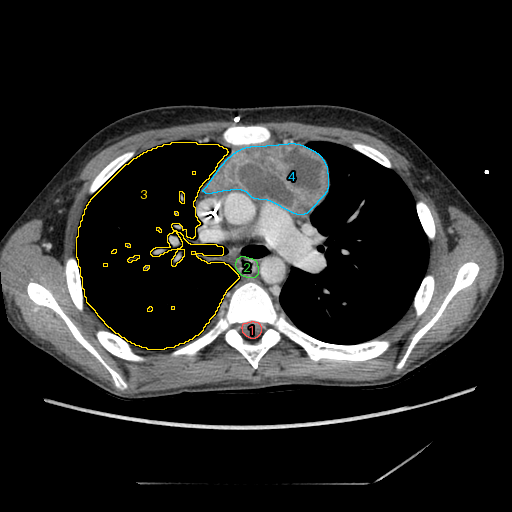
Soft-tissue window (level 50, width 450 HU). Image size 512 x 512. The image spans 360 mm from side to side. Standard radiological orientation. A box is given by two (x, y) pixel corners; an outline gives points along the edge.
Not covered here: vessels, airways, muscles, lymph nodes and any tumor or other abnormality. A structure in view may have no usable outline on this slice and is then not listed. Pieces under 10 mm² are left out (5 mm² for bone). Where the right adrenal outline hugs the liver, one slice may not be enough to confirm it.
Axial CT image, 14 y, male, with intravenous and oral contrast.
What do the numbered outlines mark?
1: spinal canal
2: esophagus
3: right lung
4: thymus
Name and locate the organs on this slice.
- Spinal canal: outline (251, 321) (258, 322) (261, 326) (261, 332) (255, 338) (250, 338) (246, 336) (242, 332) (241, 328) (243, 323)
- Right lung: outline (171, 142) (218, 144) (227, 149) (227, 154) (199, 188) (193, 202) (200, 222) (195, 228) (195, 236) (187, 237) (186, 230) (182, 230) (178, 223) (171, 226) (191, 244) (222, 246) (222, 255) (196, 255) (208, 263) (228, 264) (239, 278) (226, 291) (215, 314) (198, 335) (174, 347) (147, 349) (115, 333) (86, 302) (76, 257) (76, 237) (90, 199) (133, 158) with a hole (174, 231) (182, 245) (153, 256) (150, 252) (154, 248) (170, 246) (167, 236) with a hole (178, 249) (183, 249) (184, 255) (173, 266) (171, 260); 111.9 cm²
- Left lung: outline (315, 142) (344, 146) (394, 172) (413, 199) (417, 219) (427, 240) (427, 266) (405, 312) (378, 335) (357, 343) (331, 343) (303, 331) (280, 302) (280, 293) (293, 268) (315, 275) (328, 267) (326, 251) (330, 247) (327, 244) (330, 234) (320, 232) (311, 216) (328, 197) (332, 179) (327, 159) (312, 145) with a hole (364, 198) (366, 202) (358, 216) (346, 224) (344, 222) with a hole (341, 247) (348, 249) (350, 254) (343, 256) (339, 252) with a hole (323, 285) (331, 292) (328, 296) (321, 293); 90.5 cm²
- Thymus: outline (288, 143) (300, 144) (315, 151) (327, 166) (327, 191) (307, 213) (293, 213) (269, 200) (253, 198) (240, 189) (212, 193) (202, 191) (218, 168) (236, 151) (250, 146); 29.4 cm²
- Esophagus: outline (240, 256) (245, 256) (256, 260) (258, 266) (258, 274) (255, 277) (246, 277) (241, 275) (237, 271) (235, 267) (235, 262) (236, 259); 2.1 cm²
- Bones: outline (31, 282) (39, 284) (50, 292) (61, 310) (76, 327) (82, 337) (98, 353) (103, 361) (119, 375) (126, 385) (125, 388) (118, 389) (114, 386) (112, 382) (113, 377) (108, 369) (74, 337) (65, 321) (57, 312) (47, 306) (38, 305) (30, 298) (27, 292) (27, 287); outline (69, 260) (75, 261) (79, 274) (82, 296) (80, 309) (73, 302) (67, 286) (65, 270); outline (128, 153) (132, 153) (131, 156) (120, 165) (95, 190) (91, 191) (90, 188) (94, 180) (102, 170) (117, 158); outline (101, 331) (108, 332) (119, 337) (128, 345) (130, 351) (140, 359) (125, 359) (107, 350) (100, 343) (97, 336) (97, 334); outline (248, 283) (257, 285) (267, 294) (276, 315) (276, 321) (282, 318) (289, 325) (316, 340) (342, 346) (378, 341) (386, 342) (387, 347) (379, 355) (367, 360) (350, 361) (327, 358) (313, 360) (300, 344) (281, 331) (274, 322) (249, 320) (229, 323) (209, 343) (192, 354) (174, 353) (212, 330) (215, 333) (220, 320) (227, 318) (232, 296) (237, 289); outline (251, 126) (265, 128) (269, 136) (261, 142) (248, 144) (234, 144) (227, 141) (224, 136) (224, 134) (229, 128); outline (231, 329) (234, 329) (241, 337) (242, 342) (248, 345) (255, 346) (260, 344) (263, 335) (269, 329) (275, 330) (279, 334) (279, 339) (267, 349) (259, 359) (257, 363) (258, 365) (255, 368) (236, 348) (226, 340) (226, 334); outline (355, 144) (367, 146) (377, 150) (386, 157) (390, 165) (388, 167) (380, 163) (357, 149) (354, 146); outline (468, 262) (475, 263) (479, 268) (473, 281) (468, 286) (459, 290) (451, 298) (434, 324) (414, 344) (405, 359) (403, 365) (399, 368) (397, 366) (406, 354) (413, 337) (437, 313) (446, 296) (453, 287) (459, 269) (465, 263); outline (428, 276) (430, 276) (434, 281) (434, 289) (429, 303) (419, 315) (414, 304) (414, 301) (423, 280); outline (420, 203) (424, 204) (428, 208) (432, 216) (435, 227) (433, 237) (430, 237) (427, 234) (420, 221) (417, 210) (417, 205)
- Skin surface: outline (301, 105) (350, 108) (395, 127) (425, 153) (495, 235) (503, 255) (501, 277) (478, 319) (457, 342) (400, 379) (384, 385) (354, 388) (284, 385) (181, 393) (130, 401) (114, 397) (78, 377) (14, 328) (1, 295) (1, 236) (97, 132) (131, 114) (167, 106) (255, 108)